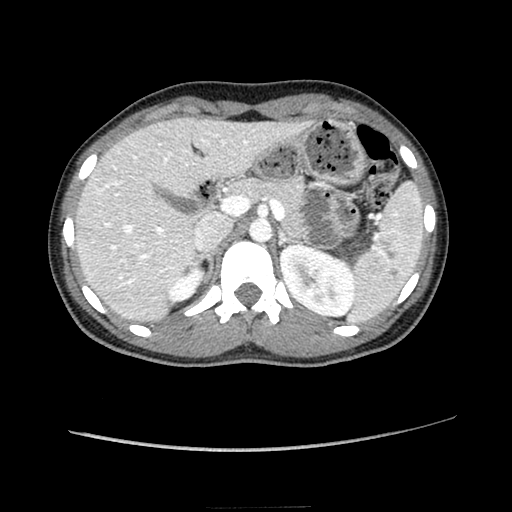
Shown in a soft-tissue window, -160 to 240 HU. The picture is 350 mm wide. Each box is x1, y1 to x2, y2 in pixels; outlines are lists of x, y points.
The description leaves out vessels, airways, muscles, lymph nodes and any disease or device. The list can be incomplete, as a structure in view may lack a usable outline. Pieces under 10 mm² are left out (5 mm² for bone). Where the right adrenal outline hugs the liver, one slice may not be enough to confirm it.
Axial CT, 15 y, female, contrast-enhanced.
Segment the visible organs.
The spinal canal is at outline [244, 284, 252, 284, 256, 286, 259, 291, 258, 299, 252, 304, 243, 303, 237, 298, 237, 290]. Liver at outline [183, 118, 243, 123, 314, 122, 293, 137, 269, 145, 254, 158, 248, 169, 239, 174, 203, 177, 188, 193, 177, 192, 160, 181, 150, 185, 151, 195, 160, 205, 194, 221, 195, 252, 185, 273, 166, 290, 170, 307, 165, 315, 150, 321, 131, 319, 106, 304, 85, 277, 76, 245, 78, 203, 94, 167, 114, 144, 147, 126]. Gallbladder at outline [155, 183, 161, 183, 169, 190, 177, 194, 195, 197, 200, 202, 201, 209, 194, 215, 182, 215, 172, 208, 160, 203, 152, 193, 152, 185]. Spleen: outline [407, 180, 414, 183, 421, 203, 422, 233, 417, 259, 385, 307, 364, 319, 348, 321, 356, 295, 354, 264, 361, 255, 373, 248, 384, 209, 397, 188]. The stomach is at outline [328, 119, 347, 124, 363, 151, 365, 168, 356, 182, 339, 184, 325, 181, 303, 166, 291, 178, 284, 180, 268, 179, 257, 172, 256, 160, 270, 147, 291, 140, 318, 122]. Pancreas: outline [299, 175, 303, 177, 304, 186, 296, 205, 289, 211, 286, 211, 282, 204, 276, 198, 270, 195, 250, 197, 242, 194, 235, 194, 230, 191, 228, 186, 231, 182, 243, 178, 282, 182, 291, 180]. Duodenum at outline [210, 177, 219, 177, 221, 178, 221, 181, 213, 201, 205, 209, 201, 201, 192, 192, 195, 186, 200, 181]. Small intestine: outline [310, 186, 323, 186, 333, 192, 343, 191, 360, 212, 361, 216, 355, 232, 343, 238, 333, 247, 322, 248, 301, 238, 292, 237, 281, 225, 286, 214, 298, 206, 302, 194]. Large intestine: outline [359, 122, 369, 124, 385, 133, 391, 140, 399, 162, 397, 178, 391, 193, 379, 208, 372, 206, 366, 196, 368, 161, 355, 129, 356, 124]. Right adrenal gland: outline [202, 253, 209, 253, 213, 257, 213, 270, 208, 281, 205, 284, 203, 283, 203, 280, 208, 270, 207, 260, 204, 258, 198, 264, 192, 265, 194, 258]. The left adrenal gland is at x1=277 y1=228 x2=302 y2=245. The right kidney is at outline [196, 267, 202, 267, 204, 269, 203, 275, 197, 288, 190, 296, 181, 301, 170, 301, 167, 296, 167, 293, 171, 285]. The left kidney is at outline [291, 245, 314, 248, 336, 258, 349, 268, 353, 277, 354, 297, 349, 309, 343, 315, 330, 316, 315, 312, 292, 296, 280, 266, 282, 250]. Bones at outline [68, 218, 71, 219, 74, 228, 74, 239, 71, 245, 68, 245, 66, 243, 63, 235, 63, 226, 66, 219]; outline [94, 154, 96, 156, 95, 165, 90, 173, 86, 177, 81, 179, 79, 177, 79, 171, 82, 164, 87, 158]; outline [83, 286, 88, 287, 96, 295, 102, 307, 105, 310, 103, 312, 98, 311, 86, 299, 82, 291]; x1=129 y1=324 x2=150 y2=336; outline [242, 241, 264, 247, 271, 259, 276, 282, 283, 283, 292, 307, 280, 303, 278, 320, 272, 323, 263, 310, 259, 312, 252, 308, 262, 294, 261, 289, 253, 282, 245, 281, 234, 290, 234, 295, 245, 309, 233, 313, 226, 321, 222, 323, 221, 317, 215, 311, 223, 302, 221, 299, 199, 313, 186, 315, 185, 312, 200, 302, 213, 285, 221, 288, 220, 274, 224, 255, 235, 243]; outline [343, 325, 354, 325, 358, 328, 358, 330, 351, 336, 342, 336, 334, 332, 334, 329, 336, 327]; outline [415, 273, 418, 275, 418, 279, 415, 286, 410, 293, 402, 301, 398, 303, 397, 300, 402, 288]; outline [402, 146, 405, 146, 413, 154, 416, 160, 416, 166, 414, 168, 409, 166, 401, 156, 400, 148]; outline [427, 205, 431, 206, 435, 215, 434, 227, 431, 231, 428, 231, 423, 224, 423, 214, 425, 207]. The skin surface is at outline [198, 80, 336, 82, 375, 100, 419, 142, 441, 186, 449, 237, 445, 264, 435, 293, 419, 321, 402, 339, 374, 353, 318, 367, 261, 363, 179, 367, 146, 361, 110, 349, 92, 339, 76, 324, 60, 296, 48, 256, 50, 213, 62, 174, 80, 146, 126, 107, 163, 88].